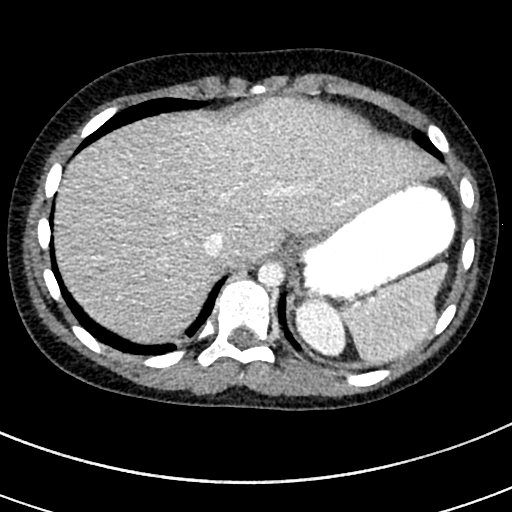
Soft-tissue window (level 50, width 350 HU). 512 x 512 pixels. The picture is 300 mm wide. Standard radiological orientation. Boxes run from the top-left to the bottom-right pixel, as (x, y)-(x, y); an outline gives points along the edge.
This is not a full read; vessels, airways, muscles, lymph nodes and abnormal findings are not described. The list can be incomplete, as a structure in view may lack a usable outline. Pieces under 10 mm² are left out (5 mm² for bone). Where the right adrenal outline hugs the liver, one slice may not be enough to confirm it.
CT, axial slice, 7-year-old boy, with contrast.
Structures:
Liver: outline (273, 96) (330, 102) (384, 134) (417, 146) (438, 162) (444, 171) (441, 175) (408, 183) (380, 196) (317, 235) (289, 235) (267, 256) (223, 272) (187, 328) (167, 341) (134, 343) (96, 322) (67, 288) (54, 253) (56, 198) (71, 160) (99, 138) (144, 118) (185, 110) (216, 111) (230, 116)
Right lung: outline (64, 290) (80, 308) (81, 311) (94, 324) (128, 343) (128, 347) (125, 350) (119, 349) (102, 340) (89, 330) (72, 310) (65, 297); outline (163, 98) (175, 98) (182, 101) (200, 104) (196, 107) (191, 107) (187, 105) (177, 109) (168, 109) (165, 111) (160, 111) (158, 113) (154, 113) (152, 115) (146, 115) (144, 117) (140, 117) (118, 127) (115, 127) (92, 141) (87, 141) (88, 138) (101, 126) (121, 112) (150, 100) (158, 100); (203, 301)-(212, 315)
Spinal canal: (230, 325)-(256, 349)
Esophagus: (283, 237)-(305, 258)
Left adrenal gland: outline (296, 270) (299, 273) (299, 283) (301, 290) (303, 292) (311, 292) (312, 294) (308, 298) (296, 298) (293, 303) (294, 310) (291, 311) (289, 307) (289, 297) (293, 288) (292, 274)
Left kidney: (295, 298)-(346, 356)
Stomach: outline (423, 181) (437, 185) (456, 214) (455, 236) (445, 252) (393, 281) (345, 301) (316, 295) (304, 286) (299, 258) (312, 241) (389, 194)
Spleen: outline (442, 262) (448, 266) (435, 295) (435, 323) (427, 335) (413, 348) (395, 357) (361, 358) (339, 309)
Left lung: (414, 133)-(437, 155)
Bones: (38, 218)-(50, 248); (43, 269)-(59, 299); (45, 164)-(61, 196); outline (74, 326) (83, 329) (95, 340) (99, 346) (98, 352) (89, 348) (79, 339) (73, 330); outline (109, 108) (115, 109) (112, 115) (96, 129) (83, 137) (82, 131) (85, 126) (94, 117); (145, 352)-(182, 367); outline (243, 280) (260, 286) (267, 295) (266, 337) (261, 339) (243, 322) (230, 331) (226, 340) (240, 351) (265, 346) (273, 354) (273, 361) (258, 359) (243, 362) (229, 356) (219, 356) (209, 364) (202, 365) (198, 359) (199, 356) (211, 346) (219, 332) (218, 315) (220, 312) (217, 302) (227, 286); (200, 322)-(213, 337); (253, 86)-(264, 93); (348, 370)-(388, 386); (429, 126)-(447, 151); outline (451, 305) (455, 307) (455, 311) (452, 318) (439, 333) (436, 333) (435, 329) (438, 320) (444, 311); (460, 179)-(473, 207); (462, 239)-(474, 268)
Skin surface: outline (288, 48) (358, 52) (409, 70) (432, 86) (454, 108) (480, 146) (495, 185) (499, 230) (485, 298) (461, 343) (417, 383) (383, 399) (339, 409) (285, 411) (164, 403) (95, 387) (59, 368) (35, 344) (20, 318) (10, 286) (6, 255) (12, 190) (22, 162) (41, 130) (88, 83) (137, 60) (185, 52) (254, 52)